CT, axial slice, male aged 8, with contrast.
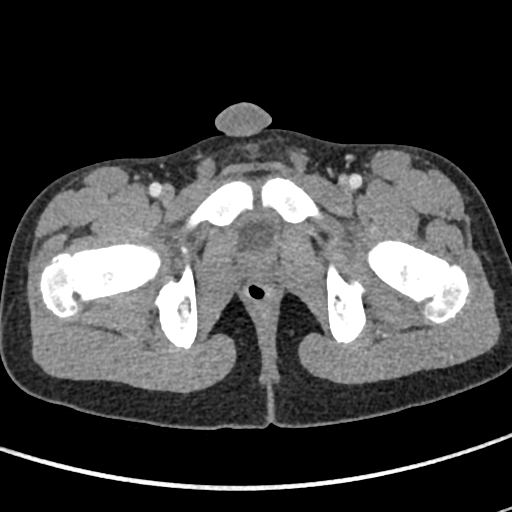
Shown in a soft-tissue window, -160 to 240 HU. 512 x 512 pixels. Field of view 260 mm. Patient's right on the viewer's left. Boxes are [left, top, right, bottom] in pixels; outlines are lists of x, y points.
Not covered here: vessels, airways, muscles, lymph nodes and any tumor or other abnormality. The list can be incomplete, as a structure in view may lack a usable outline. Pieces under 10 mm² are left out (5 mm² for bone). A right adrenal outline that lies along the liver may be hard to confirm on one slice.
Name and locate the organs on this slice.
[{"structure": "urinary bladder", "location": ["outline 262,210 275,213 281,222 281,236 277,248 273,252 265,255 235,254 231,244 231,233 235,221 240,215 246,212"]},
{"structure": "rectum", "location": ["outline 268,280 270,280 275,286 273,302 269,307 265,309 260,309 253,305 247,299 242,290 242,287 245,283 258,283"]},
{"structure": "prostate", "location": ["outline 272,256 276,259 276,270 271,277 257,281 246,281 241,278 236,264 237,259"]},
{"structure": "right proximal femur", "location": ["outline 119,244 143,245 153,249 160,258 156,276 134,289 88,300 69,318 59,317 47,308 40,292 40,278 54,256"]},
{"structure": "left proximal femur", "location": ["outline 388,239 406,242 455,264 464,274 469,290 464,304 453,317 442,323 429,321 425,315 425,301 418,301 395,290 375,274 367,253 376,244"]},
{"structure": "other bones", "location": ["outline 186,269 191,272 193,279 197,328 191,344 188,347 181,347 173,343 165,334 160,322 160,311 156,300 162,288 170,282 178,282", "outline 231,182 242,182 250,188 251,206 240,211 229,223 225,225 217,225 208,220 202,220 192,224 190,221 191,217 198,207 216,190", "outline 275,178 288,180 300,188 315,205 317,210 316,214 309,215 298,222 291,222 287,221 275,208 270,205 266,205 262,199 262,188 268,181", "outline 331,268 333,268 347,284 357,283 362,288 361,304 365,315 365,322 359,333 348,342 337,340 330,328 327,277 328,271"]},
{"structure": "skin surface", "location": ["outline 240,103 259,107 276,124 288,130 335,142 415,146 439,154 461,169 483,196 510,250 510,372 428,405 364,421 306,429 168,429 89,415 42,401 22,390 1,369 1,268 16,228 31,202 53,181 78,168 106,160 160,156 194,144 210,134 224,110"]}]